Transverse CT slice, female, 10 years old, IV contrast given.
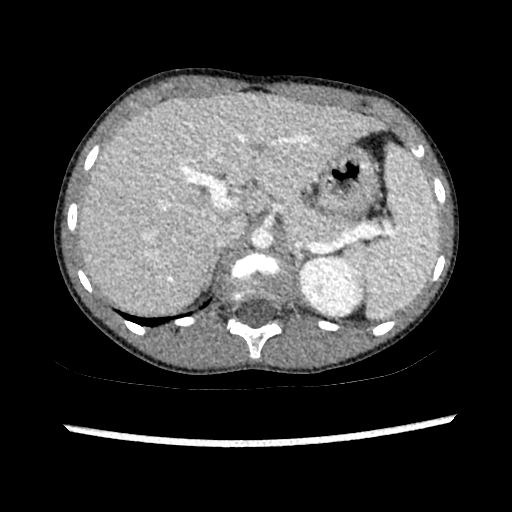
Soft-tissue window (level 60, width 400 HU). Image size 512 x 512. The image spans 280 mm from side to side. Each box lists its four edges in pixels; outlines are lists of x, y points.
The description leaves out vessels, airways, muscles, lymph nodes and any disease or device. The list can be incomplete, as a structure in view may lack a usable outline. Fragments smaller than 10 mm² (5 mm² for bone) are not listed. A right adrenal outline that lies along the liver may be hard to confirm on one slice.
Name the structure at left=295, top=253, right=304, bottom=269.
Left adrenal gland.
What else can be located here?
- Liver: outline (234, 92) (280, 96) (342, 108) (375, 118) (387, 127) (356, 138) (326, 160) (296, 192) (260, 211) (235, 244) (212, 258) (199, 292) (180, 313) (161, 317) (139, 317) (127, 313) (93, 286) (84, 266) (78, 216) (88, 178) (118, 129) (143, 108) (170, 98)
- Right lung: left=130, top=317, right=159, bottom=325
- Right adrenal gland: outline (217, 256) (219, 256) (219, 258) (215, 264) (211, 280) (208, 287) (203, 291) (202, 290) (204, 283) (212, 261)
- Spinal canal: left=237, top=296, right=275, bottom=326
- Pancreas: left=279, top=197, right=356, bottom=243
- Left kidney: outline (334, 255) (345, 258) (354, 265) (359, 286) (357, 305) (350, 313) (341, 317) (327, 315) (311, 306) (303, 297) (299, 282) (300, 269) (305, 262) (316, 257)
- Stomach: outline (351, 144) (364, 148) (373, 158) (379, 174) (379, 193) (373, 204) (361, 213) (346, 214) (326, 211) (318, 205) (316, 199) (318, 173) (326, 162)
- Spleen: outline (389, 141) (410, 153) (419, 164) (437, 208) (439, 237) (431, 273) (418, 294) (399, 311) (370, 320) (360, 304) (357, 267) (342, 251) (356, 243) (393, 238) (397, 233) (387, 201) (384, 176) (384, 157)
- Bones: left=67, top=204, right=77, bottom=230; left=78, top=270, right=92, bottom=291; left=84, top=146, right=98, bottom=170; left=124, top=321, right=144, bottom=334; left=175, top=317, right=193, bottom=326; outline (231, 319) (254, 329) (260, 328) (267, 324) (275, 323) (279, 326) (281, 331) (270, 336) (264, 342) (259, 351) (258, 357) (252, 357) (250, 355) (250, 349) (247, 342) (240, 335) (233, 334) (229, 330) (227, 326) (228, 322); left=232, top=253, right=279, bottom=278; left=318, top=321, right=338, bottom=330; left=373, top=321, right=394, bottom=335; left=412, top=145, right=423, bottom=157; left=433, top=178, right=445, bottom=202; left=433, top=256, right=444, bottom=280
- Skin surface: outline (178, 68) (215, 68) (246, 74) (311, 76) (346, 82) (389, 96) (418, 120) (437, 146) (453, 183) (458, 241) (453, 269) (443, 292) (410, 332) (365, 359) (319, 373) (290, 374) (252, 369) (190, 375) (169, 371) (140, 359) (114, 342) (85, 315) (66, 286) (54, 243) (56, 206) (66, 169) (84, 135) (117, 97) (144, 78)